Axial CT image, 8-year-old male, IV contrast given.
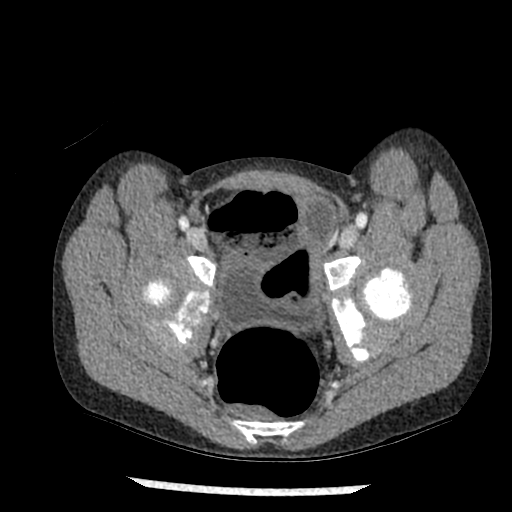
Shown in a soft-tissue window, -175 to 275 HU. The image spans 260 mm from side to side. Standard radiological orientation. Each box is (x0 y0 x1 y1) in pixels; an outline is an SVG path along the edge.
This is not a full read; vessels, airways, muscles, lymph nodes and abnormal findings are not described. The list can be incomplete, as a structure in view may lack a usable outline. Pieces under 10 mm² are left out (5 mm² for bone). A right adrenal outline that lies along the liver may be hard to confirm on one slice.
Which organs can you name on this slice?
Large bowel, bladder, rectum, head of the right femur and head of the left femur.
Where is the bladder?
Outline M227 253L248 258L259 265L261 270L258 292L267 302L304 304L315 294L320 306L318 319L303 328H293L268 321H257L236 329L226 327L219 316V286L222 263Z; (301 195 335 253).
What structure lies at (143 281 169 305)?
Head of the right femur.
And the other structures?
Large bowel: outline M246 188L279 190L296 199L301 237L294 249L306 248L311 259L312 284L305 299L273 302L263 297L261 279L270 266L222 249L210 235L206 221L210 210L234 190Z
Rectum: outline M255 324H270L294 331L315 349L321 372L320 386L313 405L304 414L279 420L249 419L230 412L218 399L213 379L216 351L228 336Z
Head of the left femur: (364 268 409 319)
Remaining bones: (170 308 191 342); (186 292 196 301); (188 256 215 284); (200 304 207 311); outline M236 421L268 423L299 422L300 425L287 434H256L254 436V440L250 441L235 425L234 423Z; (324 256 359 289); outline M334 300H337L341 304L346 300H350L361 315L364 325L361 330V338L356 345L359 348H363L367 352L368 355L365 359L358 360L354 356L352 349L347 344L332 306V302Z
Body surface (skin): outline M405 128L427 132L451 155L479 214L489 253V354L472 390L453 414L427 427L340 457L312 461L225 459L181 449L107 421L82 407L72 397L60 375L54 351V257L62 226L76 196L101 164L118 153L142 150L186 169L239 158L275 157L344 170L382 139Z